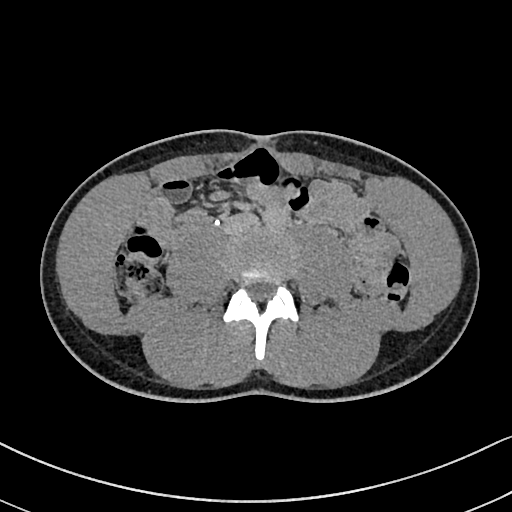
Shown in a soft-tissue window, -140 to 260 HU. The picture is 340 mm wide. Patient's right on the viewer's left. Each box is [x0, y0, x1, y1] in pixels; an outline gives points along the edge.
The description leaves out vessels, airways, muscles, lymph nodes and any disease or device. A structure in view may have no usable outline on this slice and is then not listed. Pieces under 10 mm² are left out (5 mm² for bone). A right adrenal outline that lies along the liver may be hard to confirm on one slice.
Axial CT, boy, 15 years old, contrast given.
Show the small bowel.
Outline 172,179 187,180 192,189 187,200 171,205 174,211 173,216 175,218 189,210 199,208 207,213 208,221 190,232 176,248 166,250 152,230 144,224 137,223 136,219 154,195 157,187; [208, 190, 230, 201]; outline 259,145 268,148 293,175 327,178 348,184 368,203 369,212 397,237 399,250 379,275 377,296 366,299 357,293 350,253 334,227 313,224 289,213 264,207 247,195 243,183 215,175 217,169; area 53.5 cm².
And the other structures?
Large bowel: outline 134,226 146,227 153,234 163,251 154,266 163,277 162,290 137,302 131,302 118,293 113,276 114,259; [380, 261, 411, 302]; area 17.5 cm²
Bone: outline 279,287 284,287 290,293 298,318 294,321 289,317 286,319 278,317 270,322 266,333 264,355 261,359 258,359 255,355 255,326 246,319 237,321 233,319 226,322 223,318 224,314 232,296 238,290 243,289 255,304 257,312 261,315 266,310 268,302 276,294
Body surface (skin): outline 212,129 250,134 290,130 336,134 392,154 436,185 465,220 479,263 479,285 471,317 448,353 427,372 401,387 370,397 331,403 297,401 271,395 244,395 204,403 163,401 110,385 75,359 50,323 40,288 42,250 58,211 80,184 121,154 170,136